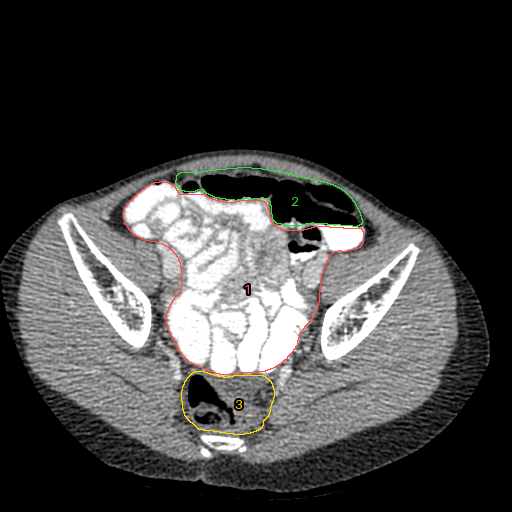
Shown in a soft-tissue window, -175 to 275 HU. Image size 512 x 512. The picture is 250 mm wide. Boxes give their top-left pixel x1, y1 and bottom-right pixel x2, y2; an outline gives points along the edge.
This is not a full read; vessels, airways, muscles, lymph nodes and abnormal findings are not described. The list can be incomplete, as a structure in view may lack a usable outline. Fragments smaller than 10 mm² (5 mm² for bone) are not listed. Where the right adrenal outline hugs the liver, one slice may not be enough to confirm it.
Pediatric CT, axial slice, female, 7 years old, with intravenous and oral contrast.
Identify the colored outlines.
1: small bowel
2: large bowel
3: rectum
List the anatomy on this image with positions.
Small bowel: outline [159, 181, 172, 184, 180, 194, 204, 194, 226, 202, 262, 200, 267, 205, 271, 221, 283, 230, 314, 226, 362, 229, 360, 247, 335, 251, 328, 258, 321, 275, 317, 309, 300, 333, 293, 351, 280, 364, 265, 371, 219, 374, 189, 362, 179, 351, 165, 319, 168, 307, 181, 288, 178, 258, 167, 246, 133, 234, 124, 223, 122, 213, 138, 192]
Large bowel: outline [237, 167, 274, 170, 333, 184, 352, 198, 363, 222, 357, 226, 326, 223, 285, 225, 272, 219, 270, 202, 265, 198, 225, 199, 201, 189, 184, 191, 175, 183, 180, 172]
Rectum: outline [194, 371, 224, 377, 263, 375, 268, 378, 274, 389, 274, 397, 262, 427, 244, 434, 198, 429, 184, 415, 181, 401, 184, 381]
Bone: outline [67, 213, 73, 215, 76, 223, 100, 252, 149, 300, 150, 331, 140, 347, 128, 343, 114, 329, 87, 290, 58, 222]; outline [203, 435, 238, 438, 243, 441, 240, 446, 244, 446, 246, 448, 241, 452, 237, 448, 231, 450, 218, 449, 216, 446, 211, 446, 203, 441, 201, 437]; x1=202 y1=450 x2=212 y2=458; outline [411, 243, 419, 250, 414, 264, 397, 297, 375, 328, 344, 355, 337, 359, 327, 359, 321, 346, 321, 331, 327, 310, 341, 297, 377, 274]
Body surface (skin): outline [223, 149, 280, 152, 307, 158, 329, 168, 426, 228, 469, 281, 485, 319, 489, 341, 487, 361, 452, 419, 413, 453, 341, 483, 291, 493, 243, 491, 152, 479, 119, 469, 97, 456, 65, 426, 39, 391, 20, 354, 1, 301, 1, 255, 32, 223, 65, 200, 174, 158]